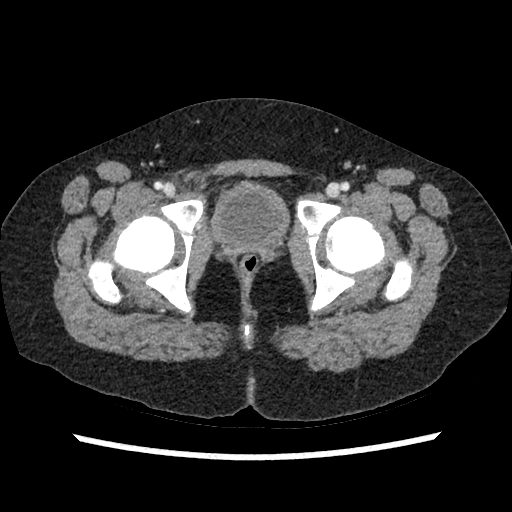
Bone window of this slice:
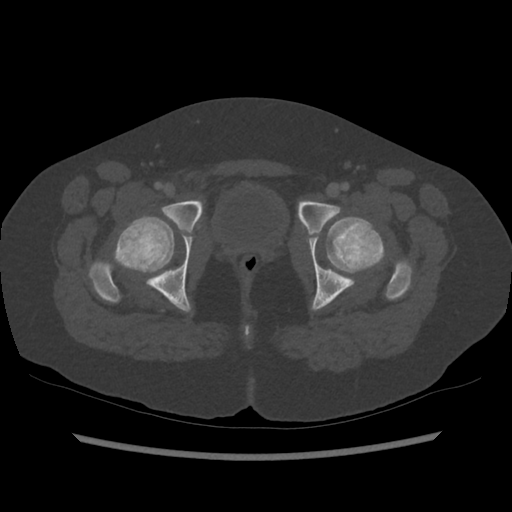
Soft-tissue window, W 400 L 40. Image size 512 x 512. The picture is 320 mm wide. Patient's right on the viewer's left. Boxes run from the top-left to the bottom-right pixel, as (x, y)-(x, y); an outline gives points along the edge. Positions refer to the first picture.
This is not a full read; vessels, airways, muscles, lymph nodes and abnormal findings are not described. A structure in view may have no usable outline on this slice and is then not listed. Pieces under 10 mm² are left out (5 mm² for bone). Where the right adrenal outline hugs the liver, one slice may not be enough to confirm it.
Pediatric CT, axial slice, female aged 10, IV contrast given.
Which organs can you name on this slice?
Urinary bladder, rectum, uterus and cervix, right femoral head and left femoral head.
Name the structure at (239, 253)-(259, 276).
Rectum.
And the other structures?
- Urinary bladder: outline (243, 181) (257, 182) (271, 188) (281, 196) (287, 206) (289, 213) (287, 228) (282, 237) (270, 247) (260, 243) (223, 245) (214, 238) (211, 217) (219, 192) (223, 188)
- Uterus and cervix: (237, 244)-(263, 253)
- Right femoral head: outline (147, 215) (163, 220) (171, 228) (174, 237) (171, 258) (163, 267) (151, 273) (116, 264) (111, 278) (121, 294) (121, 299) (118, 303) (103, 300) (95, 292) (88, 274) (91, 263) (96, 258) (113, 262) (114, 248) (122, 230) (136, 218)
- Left femoral head: outline (345, 216) (357, 216) (368, 221) (381, 238) (384, 254) (378, 262) (370, 267) (354, 272) (346, 272) (333, 265) (326, 255) (326, 233) (335, 220); (385, 258)-(412, 300)
- Other bones: outline (186, 200) (199, 200) (202, 203) (202, 213) (191, 231) (192, 241) (185, 276) (185, 294) (190, 305) (188, 311) (180, 309) (162, 293) (146, 283) (148, 278) (164, 270) (179, 267) (185, 259) (185, 244) (178, 232) (179, 229) (161, 209) (164, 206); outline (303, 200) (318, 201) (340, 208) (340, 211) (324, 224) (317, 235) (315, 256) (318, 265) (322, 268) (330, 268) (354, 281) (351, 286) (339, 293) (329, 303) (316, 310) (311, 308) (316, 293) (315, 271) (307, 241) (311, 236) (297, 215) (298, 203)
- Skin surface: outline (224, 98) (286, 100) (333, 114) (453, 170) (467, 180) (489, 205) (510, 235) (510, 297) (497, 322) (456, 357) (427, 388) (377, 409) (324, 421) (278, 422) (250, 409) (226, 417) (201, 419) (158, 411) (98, 393) (32, 361) (21, 352) (1, 297) (0, 271) (1, 221) (18, 198) (42, 172) (66, 158) (180, 108)